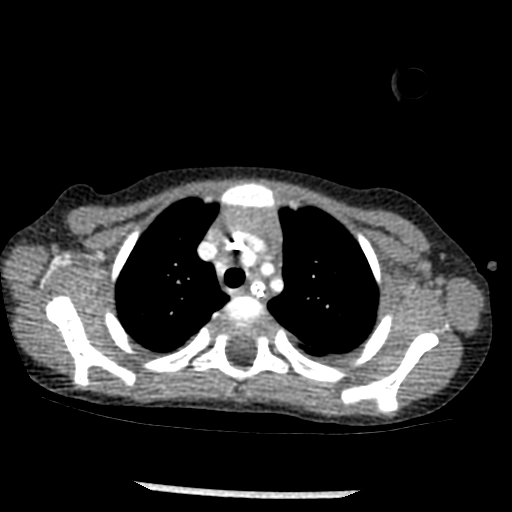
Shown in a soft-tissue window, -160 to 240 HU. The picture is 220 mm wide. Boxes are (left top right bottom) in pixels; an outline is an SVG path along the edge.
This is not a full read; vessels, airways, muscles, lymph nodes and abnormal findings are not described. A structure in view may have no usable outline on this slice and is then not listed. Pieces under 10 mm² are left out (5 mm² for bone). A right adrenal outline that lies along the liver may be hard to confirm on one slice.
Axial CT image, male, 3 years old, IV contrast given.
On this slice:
Right lung: outline M191 198L204 206L217 207L195 247V254L212 266L219 290L227 299L181 344L157 351L138 341L123 325L118 312L116 285L135 246L157 218L174 204Z; 20.2 cm²
Thymus: (214 206 280 242); 2.9 cm²
Spinal canal: (226 335 255 363)
Esophagus: (245 275 268 299)
Left lung: outline M305 208H315L342 226L363 254L377 288V305L371 328L357 345L346 351L308 352L303 347L306 344L268 308V303L284 290L285 285L282 271L284 231L280 212L284 209L297 212Z; 20.9 cm²
Bones: outline M59 296L69 298L82 323L89 344L116 365L135 376L131 385L100 365H90L87 368L86 377L88 382L85 385L76 382L74 379L76 369L74 358L67 348L59 328L46 314L47 305Z; (106 313 131 352); outline M134 232H137L135 242L118 273L113 278L112 271L116 258L125 241Z; outline M203 328L207 329L209 334V340L207 344L196 352L184 366L175 371H157L146 367L145 365L153 360L174 354L185 348L194 340Z; outline M219 335H225L227 337L225 340L224 353L228 363L237 370L247 372L252 367L258 351V339L261 337L267 339V347L269 352L286 364L287 370L282 373L270 369H263L250 376L240 378L227 374L215 367H209L204 370L195 369L196 366L193 364L194 361L214 347L216 338Z; (222 184 273 206); (226 296 261 320); outline M280 330L283 331L292 347L304 357L314 362L333 368L343 375L335 381H320L306 377L296 371L289 359L276 346L275 337Z; outline M422 333L434 334L438 342L419 357L400 382L395 395V400L397 402L395 409L389 411L381 410L374 397L362 398L348 403L344 402L342 393L345 390L366 386L392 374L400 365L412 342Z; outline M386 316H389L391 320L389 331L384 342L369 359L362 363H356L357 360L361 357L366 344L383 318Z; (359 235 380 280)
Skin surface: outline M226 165L294 170L351 186L386 188L404 194L420 205L470 257L487 284L491 338L487 353L470 381L432 413L408 421L367 427L318 424L261 413L111 407L64 397L43 387L26 367L1 304V245L70 188L84 186L115 190L165 170Z